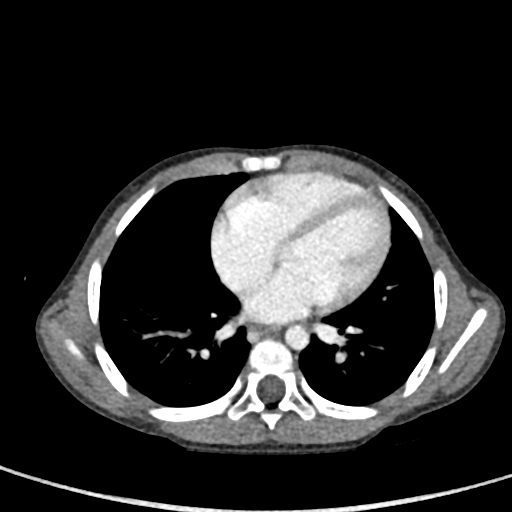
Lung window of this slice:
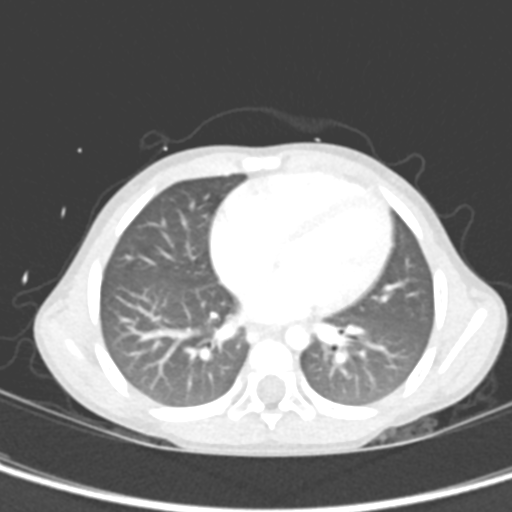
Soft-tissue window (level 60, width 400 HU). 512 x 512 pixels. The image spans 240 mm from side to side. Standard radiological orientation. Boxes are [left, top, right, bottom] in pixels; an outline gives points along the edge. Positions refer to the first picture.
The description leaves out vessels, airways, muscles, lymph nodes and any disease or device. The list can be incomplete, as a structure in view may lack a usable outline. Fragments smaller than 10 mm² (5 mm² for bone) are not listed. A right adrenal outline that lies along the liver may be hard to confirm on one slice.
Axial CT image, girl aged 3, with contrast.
Outlined structures:
[{"structure": "spinal canal", "location": ["[257, 376, 284, 402]"]},
{"structure": "right lung", "location": ["outline 232,173 243,173 247,178 219,207 211,225 209,251 220,282 237,299 239,308 214,331 213,337 220,342 242,327 249,351 233,384 221,396 199,405 164,405 133,387 106,349 99,317 102,273 120,235 161,190 179,180"]},
{"structure": "left lung", "location": ["outline 392,212 415,236 431,272 431,333 418,361 395,389 361,405 333,401 311,387 300,367 300,354 316,338 326,347 335,347 332,358 335,366 341,366 347,360 349,343 364,330 351,324 341,329 325,320 355,302 377,279 392,247"]},
{"structure": "heart", "location": ["outline 312,170 328,172 357,184 382,203 389,221 387,252 369,284 346,304 297,321 255,321 244,314 240,299 216,269 211,252 214,221 226,199 249,181 268,175"]},
{"structure": "esophagus", "location": ["[247, 323, 280, 336]"]},
{"structure": "right nipple region", "location": ["[128, 183, 139, 193]"]},
{"structure": "left nipple region", "location": ["[386, 173, 405, 191]"]},
{"structure": "bones", "location": ["[67, 340, 79, 355]", "[87, 262, 101, 322]", "outline 97,345 106,352 125,381 127,395 120,393 107,378 96,354", "outline 151,189 153,189 153,193 150,197 125,227 118,234 116,234 116,228 124,214 141,196", "outline 238,379 240,382 240,387 229,398 228,404 220,413 216,413 205,418 177,422 160,419 151,413 152,410 160,408 187,408 208,404 221,398 229,392", "outline 266,340 279,343 289,352 291,357 290,367 285,371 293,373 298,393 313,409 314,415 310,419 304,419 294,409 282,410 279,407 286,392 286,386 285,382 274,373 265,374 256,385 256,395 263,404 262,410 247,411 238,419 229,417 229,410 246,391 248,376 251,373 258,372 250,362 252,351 259,343", "[244, 158, 279, 169]", "[262, 414, 280, 428]", "outline 302,378 316,394 330,402 344,406 365,407 374,410 375,413 369,417 362,419 345,419 336,418 320,412 302,387", "outline 381,188 385,188 394,195 410,211 420,227 421,237 419,237 415,233 399,213 388,202 382,193", "outline 432,348 434,349 434,356 428,372 419,385 410,394 405,396 404,392 406,390 406,383 410,375 425,353", "[434, 270, 447, 327]", "outline 480,309 483,309 486,312 483,321 464,343 445,370 441,372 439,370 441,365 465,331 474,314"]},
{"structure": "skin surface", "location": ["outline 288,144 325,144 357,152 390,170 421,197 461,261 499,299 505,311 507,323 503,338 483,376 452,403 393,427 364,445 347,451 307,455 234,455 192,451 117,423 79,401 48,366 38,345 36,323 42,307 108,203 145,170 176,154 218,146 261,149"]}]